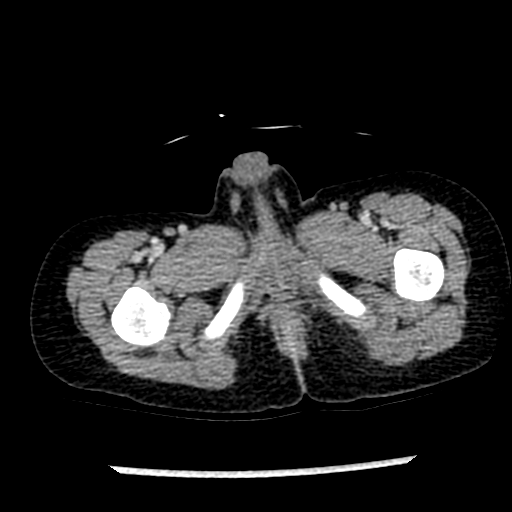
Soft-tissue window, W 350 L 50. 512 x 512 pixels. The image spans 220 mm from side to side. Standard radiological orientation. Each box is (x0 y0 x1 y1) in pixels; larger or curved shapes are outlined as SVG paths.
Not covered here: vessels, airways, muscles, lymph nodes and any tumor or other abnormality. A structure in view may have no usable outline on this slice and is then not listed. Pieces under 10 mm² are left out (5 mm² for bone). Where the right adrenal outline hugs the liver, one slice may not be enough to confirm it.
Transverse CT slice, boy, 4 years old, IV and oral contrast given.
Structures:
| Organ or tissue | Where |
|---|---|
| Right proximal femur | outline M132 286L143 288L169 310L167 330L163 337L153 345L131 344L121 338L110 324V317L114 308L126 290Z |
| Left proximal femur | (393 248 444 302) |
| Other bones | outline M238 283L242 285V300L235 315L230 321L229 325L220 335L209 338L206 335L205 330L221 309L234 286Z; outline M322 276L331 280L348 294L358 300L365 308L364 311L357 316L346 313L323 291L319 283V280Z |
| Skin surface | outline M247 153L268 157L309 190L389 172L418 170L446 177L476 196L490 212L510 247V303L486 360L466 375L402 395L349 403L305 402L250 414H209L151 407L85 391L56 377L40 359L30 330L34 284L54 242L75 224L97 216L201 209L211 199L225 169Z |